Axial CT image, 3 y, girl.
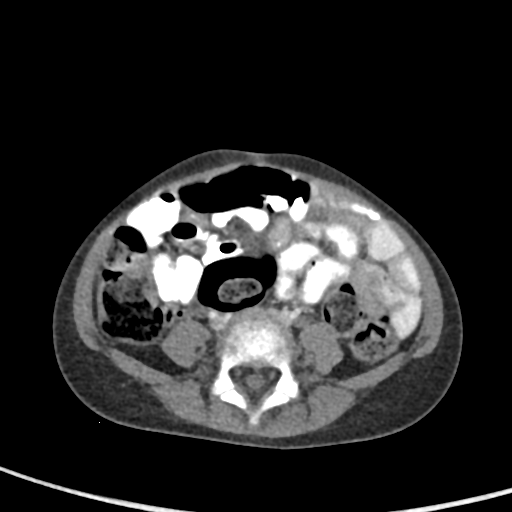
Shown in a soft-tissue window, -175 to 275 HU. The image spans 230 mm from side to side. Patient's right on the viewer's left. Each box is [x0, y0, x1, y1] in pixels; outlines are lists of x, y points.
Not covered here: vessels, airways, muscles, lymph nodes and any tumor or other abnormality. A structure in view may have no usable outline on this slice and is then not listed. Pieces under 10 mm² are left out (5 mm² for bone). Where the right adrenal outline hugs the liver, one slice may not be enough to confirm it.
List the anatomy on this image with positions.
- Large bowel: outline 120,223 138,229 147,242 155,297 161,302 179,304 186,310 155,343 114,341 104,337 98,327 98,269 108,239; outline 258,252 273,254 278,267 277,280 263,303 225,314 208,311 196,304 198,283 207,264 222,258; outline 344,280 352,284 359,303 367,314 374,318 383,314 388,314 390,317 399,346 393,353 379,361 360,362 350,351 348,339 333,334 321,317 322,300
- Small bowel: outline 243,164 281,168 326,193 369,206 383,217 409,253 420,281 422,316 406,340 400,340 389,313 374,316 364,309 356,287 347,278 336,283 313,308 275,301 272,296 280,280 280,265 276,253 272,249 264,249 262,237 252,229 239,233 245,251 213,259 201,267 190,304 158,298 149,242 137,226 119,219 134,204 151,194 196,182
- Bladder: [241, 231, 260, 248]
- Bone: outline 261,328 270,329 278,337 279,341 275,353 287,361 297,391 294,396 285,402 264,409 259,421 253,424 250,422 250,414 260,410 273,393 281,377 281,370 262,357 250,358 233,365 228,370 228,376 234,389 244,401 242,407 224,400 215,392 214,385 220,374 223,357 237,351 238,330
- Body surface (skin): outline 213,150 256,155 291,154 323,162 385,201 431,247 453,285 461,313 462,336 459,361 451,383 423,417 397,432 364,441 293,449 262,448 128,427 99,415 73,392 60,370 52,331 56,295 70,260 91,230 130,193 174,164